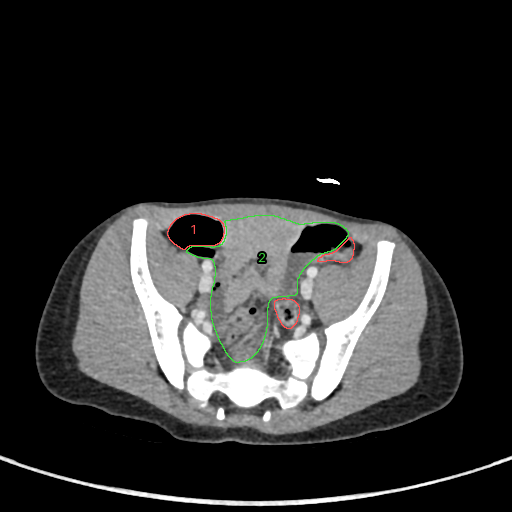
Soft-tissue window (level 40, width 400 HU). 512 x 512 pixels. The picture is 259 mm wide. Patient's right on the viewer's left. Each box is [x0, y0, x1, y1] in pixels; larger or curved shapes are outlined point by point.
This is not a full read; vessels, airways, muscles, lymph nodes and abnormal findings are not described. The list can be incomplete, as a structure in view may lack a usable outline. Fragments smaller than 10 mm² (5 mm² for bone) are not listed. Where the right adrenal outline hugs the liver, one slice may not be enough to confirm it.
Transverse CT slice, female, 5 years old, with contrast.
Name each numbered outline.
1: large intestine
2: small intestine
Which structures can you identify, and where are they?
Small intestine: outline 254,215 274,215 299,224 335,222 346,228 348,235 335,249 321,253 303,269 297,279 295,295 273,297 269,301 267,327 260,348 251,358 235,362 225,352 211,319 214,263 186,250 191,246 218,246 226,234 225,220
Large intestine: outline 189,213 201,213 219,219 224,226 224,233 221,241 215,245 190,245 185,249 182,249 174,244 167,235 168,228 176,218; outline 282,298 292,299 299,306 299,314 297,321 291,328 286,328 281,324 274,309 274,301; outline 349,237 351,237 354,243 353,255 349,261 317,261 318,258 322,255 335,251
Bones: outline 138,219 146,222 145,255 152,283 180,315 177,327 179,342 183,342 184,331 189,324 209,341 201,364 206,372 228,374 238,368 250,368 274,380 287,382 293,373 284,352 285,344 311,334 316,337 318,357 303,380 307,391 299,401 285,408 275,396 269,396 253,405 243,406 217,389 202,401 194,397 185,385 177,387 168,379 154,351 144,311 132,282 130,251 134,222 with a hole 184,354 196,368 185,382 183,379; outline 381,241 390,242 393,245 389,274 381,300 359,335 338,383 326,396 317,399 312,395 311,387 326,347 326,329 349,317 360,305 372,279 378,244
Skin surface: outline 231,197 303,202 338,214 385,222 408,236 440,275 457,315 463,366 459,385 449,402 411,423 347,441 309,446 262,446 183,441 145,423 69,403 55,396 38,373 36,335 56,276 80,240 106,218 133,204 194,204